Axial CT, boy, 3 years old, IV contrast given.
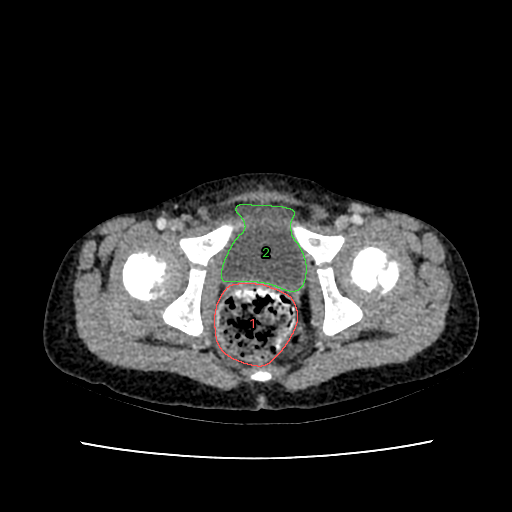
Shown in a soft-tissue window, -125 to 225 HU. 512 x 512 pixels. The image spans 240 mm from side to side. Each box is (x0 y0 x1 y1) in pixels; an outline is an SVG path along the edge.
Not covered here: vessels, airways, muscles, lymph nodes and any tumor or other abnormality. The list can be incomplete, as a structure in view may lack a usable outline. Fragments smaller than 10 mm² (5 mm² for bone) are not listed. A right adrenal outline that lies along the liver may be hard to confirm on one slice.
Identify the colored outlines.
1: rectum
2: urinary bladder
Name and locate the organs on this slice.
Right proximal femur: (122 252 168 301)
Rectum: outline M238 283L263 284L277 289L291 297L297 310V322L289 340L265 365H251L233 359L221 350L216 341V304L226 287Z
Urinary bladder: outline M239 204L282 206L294 211L290 223L291 234L298 243L306 264L305 279L298 290L289 291L256 281L222 280L224 259L245 226L235 210Z
Left proximal femur: (350 246 399 294)
Other bones: outline M193 268L205 271L199 308L202 330L198 335L188 334L179 328L166 323L163 318V313L166 308L184 293L188 286L190 271Z; outline M224 225L231 227L229 237L224 246L211 256L205 265L191 261L181 248L180 241L185 238L205 235Z; (252 371 270 380); outline M296 227H301L321 235L341 236L344 239V241L330 261H323L317 264L315 259L300 245L294 233V228Z; outline M327 268L332 269L333 280L340 295L351 300L359 307L362 313V316L358 321L332 335L326 334L323 330L325 302L317 272L319 269Z
Outer skin contour: outline M260 172L305 178L345 196L403 212L429 224L446 237L465 265L477 303V334L467 356L451 369L428 379L359 399L314 409L277 411H220L149 403L75 378L51 361L43 338L46 305L58 268L80 237L114 216L148 208L206 182Z